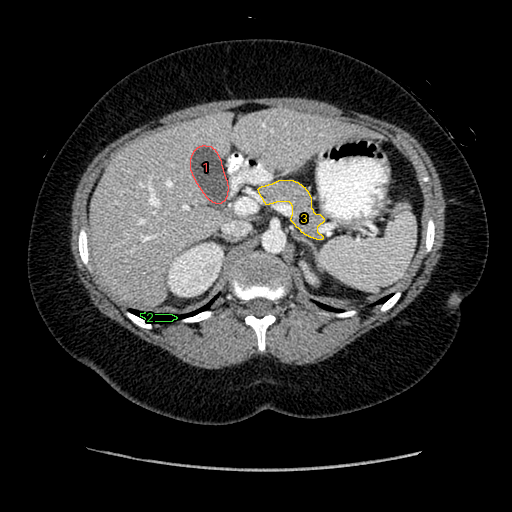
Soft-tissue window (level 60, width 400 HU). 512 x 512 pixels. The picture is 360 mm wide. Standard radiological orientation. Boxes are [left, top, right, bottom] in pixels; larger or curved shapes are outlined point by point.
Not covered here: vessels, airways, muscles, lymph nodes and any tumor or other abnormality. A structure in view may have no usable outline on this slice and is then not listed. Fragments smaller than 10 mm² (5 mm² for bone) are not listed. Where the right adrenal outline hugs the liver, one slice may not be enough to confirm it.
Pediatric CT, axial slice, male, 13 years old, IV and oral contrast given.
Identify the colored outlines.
1: gallbladder
2: right lung
3: pancreas
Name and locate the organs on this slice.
[{"structure": "liver", "location": ["outline 270,108 356,124 387,139 369,136 334,139 290,171 272,169 233,143 225,158 211,144 196,145 188,159 189,173 196,187 213,207 241,217 225,220 211,235 172,257 166,268 166,294 159,304 130,303 111,293 96,271 89,218 92,197 112,159 142,138 215,112 231,112 233,126 247,114"]},
{"structure": "right lung", "location": ["[140, 312, 177, 321]"]},
{"structure": "right kidney", "location": ["[167, 242, 223, 297]"]},
{"structure": "gallbladder", "location": ["[190, 145, 228, 203]"]},
{"structure": "right adrenal gland", "location": ["[213, 233, 243, 243]"]},
{"structure": "large intestine", "location": ["[225, 151, 243, 174]"]},
{"structure": "duodenum", "location": ["outline 249,155 256,158 267,170 273,174 273,180 269,183 259,185 252,185 246,183 238,190 233,198 228,199 230,189 229,177 231,175 236,174 239,171 245,158"]},
{"structure": "spinal canal", "location": ["[249, 298, 269, 315]"]},
{"structure": "pancreas", "location": ["outline 278,180 293,180 301,184 308,191 311,197 311,207 313,211 324,218 324,221 317,227 317,231 323,236 322,239 310,237 295,226 290,220 292,206 288,201 277,201 265,204 257,189"]},
{"structure": "left adrenal gland", "location": ["outline 293,229 295,229 300,236 307,238 312,242 316,248 317,259 322,271 319,271 317,268 315,257 311,247 307,243 297,240 291,234 291,231"]},
{"structure": "left kidney", "location": ["outline 299,260 303,260 306,262 312,271 319,278 319,285 317,287 314,287 307,282 298,264"]},
{"structure": "stomach", "location": ["outline 350,138 376,143 386,154 390,167 389,189 382,210 372,220 353,228 340,225 320,212 315,182 315,167 320,150 332,142"]},
{"structure": "spleen", "location": ["outline 399,202 409,204 416,222 413,254 399,278 377,292 368,292 340,281 322,266 320,251 329,240 337,236 380,238"]},
{"structure": "skeleton", "location": ["[78, 231, 88, 263]", "[128, 313, 150, 328]", "[184, 312, 210, 321]", "outline 234,282 236,282 243,290 252,286 264,286 271,290 276,290 282,287 283,292 279,297 273,299 259,295 251,297 249,299 243,299 236,293", "outline 249,315 252,315 258,319 261,319 267,315 272,315 275,318 275,320 265,330 265,346 262,350 258,347 258,340 255,330 245,322 245,318", "[338, 311, 354, 316]", "[381, 293, 399, 310]", "[426, 221, 434, 250]"]},
{"structure": "outer skin contour", "location": ["outline 251,38 290,40 328,48 380,69 408,89 448,131 473,174 487,220 487,256 477,284 463,303 459,326 450,346 424,377 401,393 369,407 329,417 295,417 276,411 262,411 225,425 194,425 151,411 127,399 60,345 42,319 30,289 30,229 40,189 55,157 88,111 119,80 137,68 183,48"]}]